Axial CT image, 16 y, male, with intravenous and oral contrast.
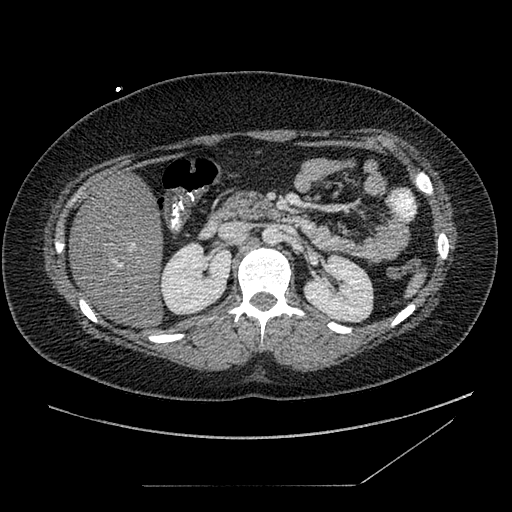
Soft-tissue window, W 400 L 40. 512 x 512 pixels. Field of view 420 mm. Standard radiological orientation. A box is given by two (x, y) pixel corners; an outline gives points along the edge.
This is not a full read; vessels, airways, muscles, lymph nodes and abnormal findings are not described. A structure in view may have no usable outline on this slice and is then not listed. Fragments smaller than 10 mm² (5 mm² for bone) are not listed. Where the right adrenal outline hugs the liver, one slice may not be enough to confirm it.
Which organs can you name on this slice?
Liver, large intestine, right kidney, duodenum, spinal canal, small intestine, left kidney and spleen.
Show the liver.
Outline (124, 169) (140, 176) (149, 188) (160, 227) (158, 291) (163, 318) (153, 327) (132, 327) (105, 317) (77, 285) (70, 267) (70, 229) (85, 195) (98, 180).
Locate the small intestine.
Outline (312, 157) (337, 160) (370, 157) (387, 180) (411, 189) (415, 196) (416, 213) (411, 220) (410, 240) (401, 254) (375, 262) (351, 253) (324, 251) (287, 219) (288, 215) (306, 217) (340, 236) (357, 239) (369, 234) (386, 217) (386, 206) (365, 188) (360, 175) (333, 177) (307, 192) (300, 191) (294, 183) (296, 173) (300, 165).
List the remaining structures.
Large intestine: outline (183, 154) (211, 156) (221, 166) (221, 178) (197, 202) (180, 239) (174, 240) (164, 229) (156, 195) (160, 188) (162, 167); outline (415, 257) (419, 258) (420, 265) (418, 269) (413, 273) (400, 280) (394, 280) (387, 275) (387, 266) (396, 266)
Right kidney: outline (192, 242) (201, 245) (207, 255) (219, 250) (228, 250) (230, 266) (225, 288) (220, 296) (200, 311) (181, 315) (173, 312) (166, 305) (161, 290) (161, 279) (171, 257) (183, 246)
Duodenum: outline (238, 190) (248, 190) (263, 196) (283, 212) (285, 216) (284, 218) (227, 217) (220, 222) (211, 238) (201, 239) (199, 236) (200, 232) (211, 215) (229, 196)
Spinal canal: (251, 293)-(274, 309)
Left kidney: outline (331, 255) (338, 255) (353, 262) (369, 278) (373, 289) (373, 306) (371, 313) (361, 321) (345, 323) (336, 320) (311, 305) (304, 296) (305, 283) (322, 271) (327, 258)
Spleen: outline (422, 268) (425, 270) (425, 278) (423, 283) (414, 296) (409, 299) (406, 299) (404, 297) (404, 294) (408, 285) (414, 275)
Bones: (56, 243)-(62, 250); outline (82, 301) (92, 311) (95, 317) (94, 320) (89, 318) (83, 312) (80, 306) (80, 303); (151, 334)-(180, 342); outline (261, 248) (274, 250) (287, 261) (289, 280) (284, 297) (290, 307) (301, 311) (300, 315) (282, 313) (273, 316) (267, 320) (263, 329) (255, 317) (244, 312) (236, 317) (233, 312) (242, 302) (242, 289) (238, 278) (240, 264) (250, 252) with a hole (259, 291) (268, 292) (276, 298) (275, 304) (266, 311) (261, 311) (249, 302) (251, 297); (329, 323)-(349, 333); outline (408, 306) (413, 306) (413, 310) (411, 313) (398, 323) (393, 323) (396, 316); (416, 174)-(431, 192); (438, 235)-(448, 256)
Skin surface: outline (241, 70) (329, 78) (374, 88) (421, 114) (469, 160) (493, 208) (497, 260) (489, 293) (477, 319) (448, 355) (407, 377) (348, 395) (287, 402) (248, 398) (187, 403) (133, 395) (75, 375) (47, 361) (23, 337) (2, 287) (1, 235) (16, 195) (39, 158) (74, 123) (119, 94) (180, 76)